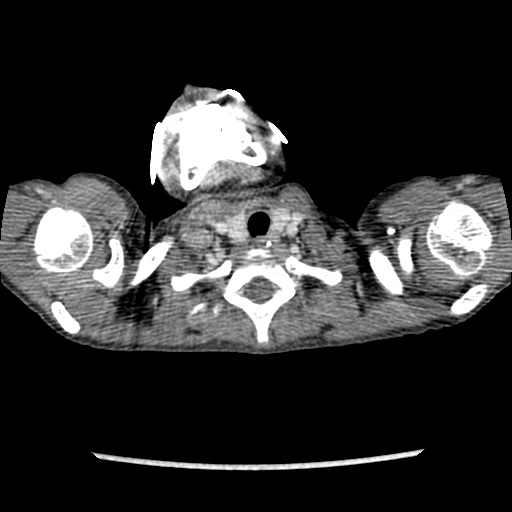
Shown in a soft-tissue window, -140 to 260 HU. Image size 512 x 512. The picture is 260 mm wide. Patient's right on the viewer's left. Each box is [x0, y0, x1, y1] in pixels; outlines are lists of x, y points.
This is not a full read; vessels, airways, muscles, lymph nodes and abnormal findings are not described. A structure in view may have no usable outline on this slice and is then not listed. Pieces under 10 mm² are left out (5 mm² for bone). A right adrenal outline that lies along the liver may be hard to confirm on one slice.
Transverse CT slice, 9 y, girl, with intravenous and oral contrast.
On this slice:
[{"structure": "spinal canal", "location": ["outline 260,275 267,278 271,282 273,287 272,295 268,300 257,302 251,300 246,295 245,286 246,283 252,277"]},
{"structure": "esophagus", "location": ["[257, 236, 279, 249]"]},
{"structure": "bones", "location": ["outline 55,207 79,213 88,224 92,235 91,251 86,260 79,267 67,272 48,271 42,267 37,260 39,255 34,249 38,225 44,214", "outline 56,301 60,302 67,312 78,323 79,329 76,332 71,333 64,329 54,316 51,310 51,305", "outline 112,239 118,240 121,247 123,253 123,267 117,281 112,286 109,287 104,285 100,281 94,279 93,273 94,270 104,268 109,263 112,257 112,249 110,246 110,240", "outline 162,242 171,242 163,259 150,274 139,282 133,284 132,281 136,275 141,259 152,247", "outline 227,260 231,262 231,266 229,272 225,275 219,277 202,277 181,291 176,291 171,284 173,276 180,277 186,273 207,274 217,269", "outline 209,128 218,128 220,132 222,132 224,128 229,128 239,132 248,141 242,149 238,150 239,153 243,157 256,158 258,156 258,153 254,148 256,148 260,153 259,159 255,162 251,162 245,158 239,160 231,157 221,158 219,156 220,150 224,147 232,146 224,142 214,142 211,145 210,150 203,158 205,162 213,161 197,183 189,183 200,169 197,163 191,166 188,165 190,149 199,141 201,134", "outline 262,263 272,267 277,264 279,265 296,285 294,287 294,294 279,306 272,315 267,327 267,340 260,342 258,341 257,330 252,319 243,309 229,302 224,297 224,293 236,270 251,264 261,265 with a hole 257,274 262,274 281,288 270,300 263,304 255,304 242,297 237,291 252,276", "[246, 249, 269, 259]", "outline 290,256 295,257 300,262 309,266 323,268 331,272 337,270 341,275 341,279 336,284 330,285 318,277 308,273 302,273 298,275 296,273 289,271 286,267 285,262 286,259", "outline 375,250 379,251 381,254 385,256 391,264 393,270 402,285 400,293 392,293 377,278 370,264 370,256 372,252", "[397, 239, 412, 272]", "outline 451,202 472,208 491,235 491,244 483,250 485,259 482,268 467,275 457,274 449,264 434,256 427,243 426,236 430,224 437,221 438,219 435,217", "outline 478,285 485,285 486,291 484,292 481,299 471,309 466,312 452,312 451,307 453,304 471,288"]},
{"structure": "skin surface", "location": ["outline 192,85 235,92 263,112 279,133 291,178 321,207 341,218 357,216 378,192 410,178 466,173 492,177 499,184 510,209 510,286 475,314 455,325 337,347 269,354 112,351 85,346 60,335 1,286 1,209 10,191 25,180 60,180 80,173 96,173 122,185 149,215 165,215 171,209 172,201 154,170 152,140 172,102 181,91"]}]